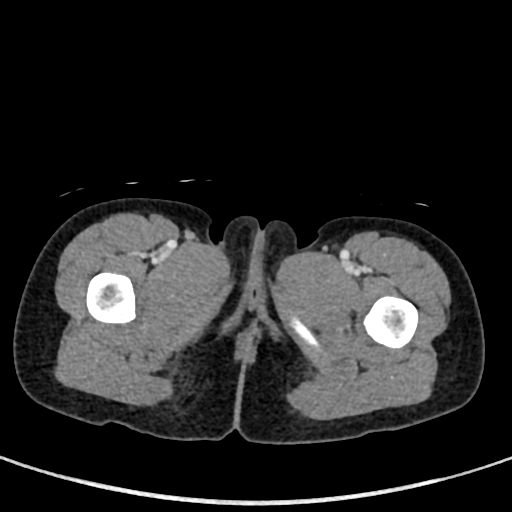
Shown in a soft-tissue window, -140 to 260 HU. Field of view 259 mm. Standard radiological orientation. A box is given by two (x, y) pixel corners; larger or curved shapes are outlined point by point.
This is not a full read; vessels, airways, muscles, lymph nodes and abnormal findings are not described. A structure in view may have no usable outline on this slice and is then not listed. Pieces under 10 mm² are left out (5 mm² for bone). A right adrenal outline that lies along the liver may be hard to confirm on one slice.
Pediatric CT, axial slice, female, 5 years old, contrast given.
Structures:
The upper right femur is at outline (102, 272) (122, 274) (131, 280) (135, 297) (135, 318) (133, 320) (127, 323) (102, 322) (95, 319) (89, 313) (86, 307) (88, 283) (95, 275). Upper left femur at outline (387, 295) (410, 302) (418, 312) (418, 323) (412, 338) (408, 343) (399, 348) (389, 347) (372, 339) (367, 334) (362, 323) (376, 300). The remaining bones are at (296, 324)-(313, 341). Body surface (skin) at outline (126, 197) (184, 202) (201, 210) (217, 226) (240, 217) (282, 222) (303, 238) (310, 237) (332, 220) (349, 216) (381, 216) (421, 226) (456, 254) (475, 292) (484, 334) (483, 371) (475, 393) (455, 413) (419, 427) (308, 446) (265, 445) (236, 437) (213, 441) (173, 441) (122, 427) (87, 426) (51, 413) (25, 392) (14, 365) (14, 326) (24, 286) (40, 251) (64, 221) (92, 204).